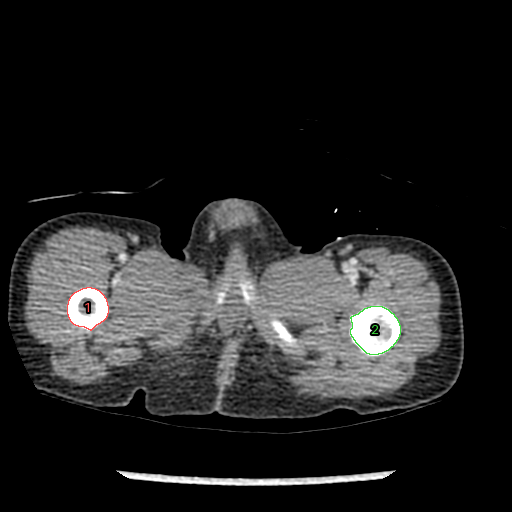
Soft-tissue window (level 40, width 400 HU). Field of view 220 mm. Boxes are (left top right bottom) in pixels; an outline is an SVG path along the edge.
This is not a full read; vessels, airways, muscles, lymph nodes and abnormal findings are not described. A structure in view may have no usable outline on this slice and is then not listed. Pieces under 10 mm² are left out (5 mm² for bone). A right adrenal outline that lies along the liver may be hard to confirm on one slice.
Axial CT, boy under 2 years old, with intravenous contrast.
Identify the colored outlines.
1: right proximal femur
2: left proximal femur
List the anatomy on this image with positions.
Right proximal femur: (67 287 108 330)
Left proximal femur: (350 306 400 354)
Other bones: (272 321 293 342)
Skin surface: outline M225 199H242L259 205L292 240L307 248L319 247L349 235L383 234L412 238L437 251L455 277L463 320V358L457 378L448 391L436 401L415 409L371 414L334 412L296 420L164 416L138 404L93 408L45 393L23 361L9 318L10 273L15 255L26 237L56 216L90 211L143 220L152 225L169 245L178 246L200 213L209 205Z